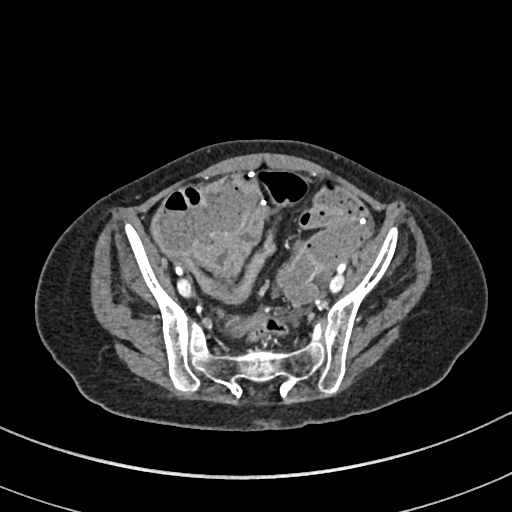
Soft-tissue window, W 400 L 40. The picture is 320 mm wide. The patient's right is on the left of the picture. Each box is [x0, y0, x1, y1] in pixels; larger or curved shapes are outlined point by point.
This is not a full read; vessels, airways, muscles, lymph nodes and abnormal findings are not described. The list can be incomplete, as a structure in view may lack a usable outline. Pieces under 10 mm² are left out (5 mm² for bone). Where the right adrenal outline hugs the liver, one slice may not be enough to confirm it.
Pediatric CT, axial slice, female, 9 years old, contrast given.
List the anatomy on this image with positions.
- Large intestine: outline 274,169 291,170 304,180 307,191 298,203 272,213 268,189 258,181 259,200 241,226 208,231 190,247 187,255 202,272 216,282 235,286 275,220 281,217 273,234 276,252 264,261 249,297 238,304 216,299 200,287 179,256 169,256 158,247 150,230 151,221 175,188 206,186 236,172; outline 218,309 221,309 230,314 240,316 248,316 255,313 261,313 265,315 265,317 249,329 243,336 234,337 230,335 222,326 215,312; outline 326,183 335,184 357,197 371,215 373,230 358,249 336,266 327,287 316,299 296,304 285,295 276,275 298,240 306,241 327,227 304,229 298,223 300,215 312,207 315,192; 64.0 cm²
- Small intestine: outline 260,205 269,209 269,216 263,223 261,238 248,255 237,281 233,284 223,283 195,261 192,256 192,248 197,241 209,233 231,232 240,229 245,225 254,208; 11.7 cm²
- Rectum: outline 267,318 273,318 282,323 288,329 288,332 285,335 268,334 260,341 254,343 249,337 250,332; 2.3 cm²
- Bones: outline 127,224 138,235 148,263 160,287 181,308 187,318 187,366 199,382 195,389 178,389 170,376 163,335 162,313 137,262 125,230; outline 194,323 201,329 207,353 218,359 243,357 251,352 297,353 312,343 314,330 319,324 321,333 316,341 323,349 323,358 311,374 298,379 284,397 280,393 280,387 290,379 289,375 277,375 267,379 237,375 233,380 241,389 241,394 237,397 225,384 216,381 192,363 194,355 190,350 190,341; outline 393,227 397,230 393,254 385,271 362,298 355,313 341,381 335,391 323,391 320,386 322,375 328,363 325,336 328,313 351,289 355,289 361,283 376,260 388,232
- Skin surface: outline 254,139 295,140 331,150 416,192 440,208 465,235 483,269 487,309 479,333 443,379 427,391 371,413 294,431 248,435 202,433 134,421 98,407 79,391 49,353 38,333 34,313 36,287 50,251 75,220 114,190 204,146